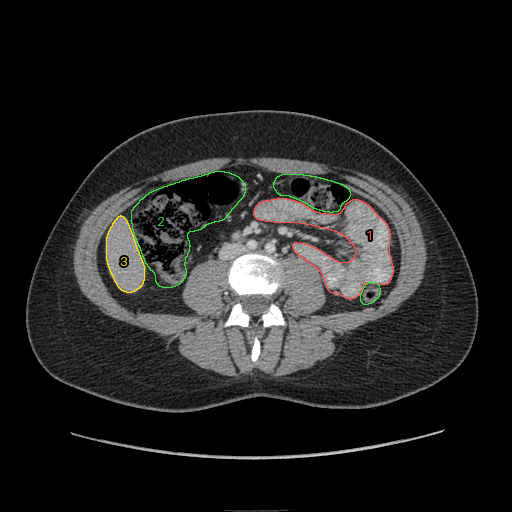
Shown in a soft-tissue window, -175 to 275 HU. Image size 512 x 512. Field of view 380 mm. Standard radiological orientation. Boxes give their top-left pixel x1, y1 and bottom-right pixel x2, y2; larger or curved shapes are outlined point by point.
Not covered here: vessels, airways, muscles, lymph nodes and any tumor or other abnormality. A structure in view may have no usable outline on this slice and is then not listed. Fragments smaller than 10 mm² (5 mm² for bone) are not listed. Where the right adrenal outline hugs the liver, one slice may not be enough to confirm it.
Transverse CT slice, female, 15 years old, IV and oral contrast given.
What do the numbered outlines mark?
1: small intestine
2: large intestine
3: liver
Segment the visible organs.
Liver at outline [120, 215, 126, 219, 129, 225, 144, 265, 143, 283, 139, 288, 131, 292, 123, 291, 117, 286, 106, 260, 106, 237, 112, 223]; 11.7 cm². Large intestine: outline [214, 171, 238, 176, 245, 186, 244, 195, 224, 219, 187, 234, 190, 246, 184, 263, 185, 277, 175, 286, 159, 286, 134, 236, 131, 210, 153, 190]; outline [281, 174, 303, 174, 331, 180, 346, 186, 350, 191, 350, 196, 341, 205, 338, 211, 322, 211, 288, 195, 278, 194, 273, 187, 273, 182, 275, 178]; outline [368, 282, 377, 283, 380, 288, 380, 293, 379, 296, 373, 302, 363, 304, 360, 301, 360, 294, 363, 287]; 53.3 cm². Small intestine: outline [277, 198, 294, 200, 326, 214, 339, 213, 352, 199, 369, 205, 389, 228, 389, 254, 393, 266, 390, 281, 385, 284, 367, 282, 360, 294, 350, 299, 330, 292, 322, 274, 296, 253, 292, 244, 308, 244, 339, 262, 348, 262, 354, 257, 354, 246, 342, 234, 330, 229, 299, 222, 265, 221, 254, 216, 254, 208, 259, 202]; 36.6 cm². Bones at outline [237, 304, 241, 307, 242, 311, 249, 318, 245, 326, 227, 324, 232, 309]; outline [247, 254, 264, 256, 270, 260, 256, 258, 253, 262, 258, 266, 258, 268, 255, 269, 253, 273, 257, 276, 264, 277, 269, 283, 275, 283, 277, 285, 274, 291, 265, 294, 238, 293, 231, 286, 228, 279, 232, 266, 239, 257]; x1=252 y1=340 x2=259 y2=360; outline [272, 305, 276, 306, 281, 313, 283, 319, 283, 323, 281, 325, 264, 325, 262, 317, 269, 311]. The skin surface is at outline [244, 110, 297, 112, 353, 128, 390, 151, 424, 187, 461, 246, 477, 296, 477, 325, 473, 342, 463, 361, 446, 377, 393, 403, 371, 409, 331, 409, 274, 397, 250, 397, 196, 411, 156, 413, 124, 407, 72, 389, 42, 366, 28, 338, 28, 291, 42, 249, 84, 179, 108, 153, 144, 130, 181, 118].